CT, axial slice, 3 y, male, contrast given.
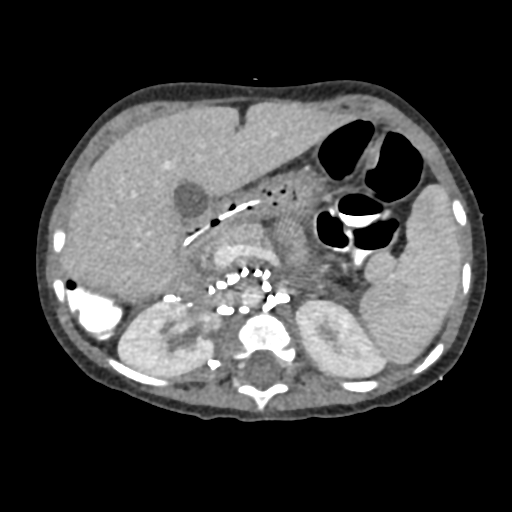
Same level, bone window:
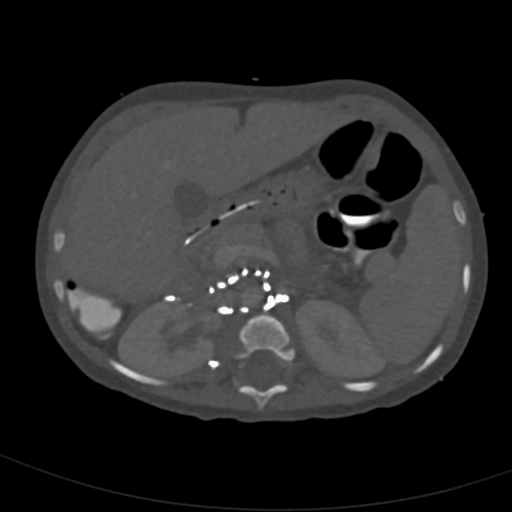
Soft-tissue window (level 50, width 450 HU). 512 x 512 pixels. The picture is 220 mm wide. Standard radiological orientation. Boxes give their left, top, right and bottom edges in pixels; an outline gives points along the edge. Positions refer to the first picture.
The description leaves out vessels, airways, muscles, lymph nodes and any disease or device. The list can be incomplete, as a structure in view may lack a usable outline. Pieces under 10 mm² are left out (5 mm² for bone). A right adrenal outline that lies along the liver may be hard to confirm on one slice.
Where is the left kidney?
Outline (310, 299) (328, 299) (344, 306) (384, 357) (385, 366) (374, 375) (357, 378) (329, 375) (316, 367) (302, 346) (295, 318) (296, 309).
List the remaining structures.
Spinal canal: left=243, top=352, right=282, bottom=388
Liver: outline (259, 102) (306, 106) (354, 116) (327, 131) (297, 155) (223, 193) (213, 194) (206, 184) (193, 177) (176, 180) (170, 187) (169, 200) (179, 219) (177, 250) (187, 268) (182, 280) (172, 289) (141, 301) (130, 301) (93, 287) (67, 270) (62, 262) (62, 253) (70, 214) (87, 173) (116, 139) (161, 116) (202, 106) (236, 109) (238, 125) (242, 127) (248, 109)
Gallbladder: left=171, top=179, right=211, bottom=219
Spleen: outline (430, 184) (443, 187) (453, 209) (459, 281) (434, 337) (412, 361) (399, 364) (386, 358) (361, 321) (359, 304) (370, 286) (364, 269) (369, 258) (377, 252) (385, 252) (396, 260) (400, 258) (407, 245) (406, 226) (412, 204)
Stomach: left=257, top=170, right=324, bottom=215
Pancreas: left=214, top=222, right=263, bottom=244
Duodenum: outline (252, 188) (257, 189) (266, 199) (271, 215) (265, 219) (246, 221) (222, 229) (206, 243) (194, 263) (187, 263) (179, 250) (183, 226) (189, 221) (206, 215) (214, 202) (220, 197) (237, 190)
Small intestine: outline (352, 188) (391, 205) (391, 214) (388, 217) (379, 215) (365, 225) (349, 227) (349, 249) (332, 262) (326, 286) (321, 291) (307, 292) (292, 286) (282, 274) (282, 261) (271, 236) (272, 221) (278, 216) (321, 206)
Large intestine: left=65, top=274, right=122, bottom=341; outline (355, 119) (381, 122) (409, 137) (418, 147) (426, 163) (426, 173) (423, 184) (412, 196) (404, 201) (385, 202) (355, 184) (330, 177) (321, 167) (318, 144) (330, 131); outline (391, 215) (398, 217) (402, 223) (401, 231) (394, 247) (390, 251) (379, 249) (373, 252) (366, 259) (362, 268) (356, 270) (350, 259) (352, 244) (352, 233) (350, 228) (358, 226) (364, 227) (379, 217) (387, 219)
Right kidney: outline (163, 301) (179, 302) (187, 308) (184, 316) (168, 321) (162, 328) (162, 333) (169, 341) (167, 350) (169, 352) (182, 350) (200, 340) (210, 339) (213, 342) (213, 355) (191, 370) (162, 378) (142, 373) (122, 362) (117, 353) (117, 344) (136, 316)
Bones: left=53, top=280, right=64, bottom=300; left=54, top=231, right=65, bottom=251; outline (110, 360) (113, 360) (142, 374) (163, 380) (166, 383) (163, 385) (154, 385) (135, 380) (115, 369) (110, 364); outline (264, 310) (267, 310) (267, 313) (270, 316) (278, 320) (287, 332) (289, 341) (282, 348) (284, 350) (293, 349) (294, 356) (290, 362) (281, 359) (269, 349) (256, 349) (246, 357) (242, 358) (235, 356) (246, 351) (239, 338) (240, 330) (250, 318) (261, 314); left=238, top=383, right=287, bottom=408; left=343, top=381, right=376, bottom=392; outline (439, 344) (441, 344) (443, 348) (438, 357) (421, 371) (414, 372); left=453, top=200, right=465, bottom=225; left=462, top=264, right=470, bottom=292
Skin surface: outline (332, 80) (375, 84) (406, 101) (446, 144) (473, 191) (485, 233) (486, 282) (475, 324) (452, 367) (432, 385) (392, 405) (345, 416) (283, 421) (187, 415) (113, 389) (84, 372) (58, 342) (44, 315) (36, 277) (36, 242) (41, 213) (51, 186) (67, 157) (94, 121) (125, 96) (157, 84) (213, 82) (286, 86)